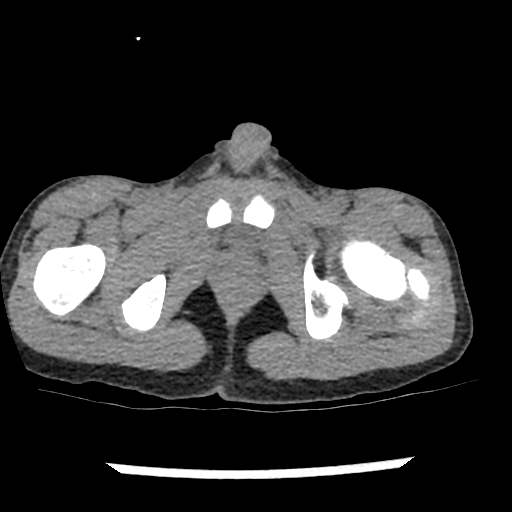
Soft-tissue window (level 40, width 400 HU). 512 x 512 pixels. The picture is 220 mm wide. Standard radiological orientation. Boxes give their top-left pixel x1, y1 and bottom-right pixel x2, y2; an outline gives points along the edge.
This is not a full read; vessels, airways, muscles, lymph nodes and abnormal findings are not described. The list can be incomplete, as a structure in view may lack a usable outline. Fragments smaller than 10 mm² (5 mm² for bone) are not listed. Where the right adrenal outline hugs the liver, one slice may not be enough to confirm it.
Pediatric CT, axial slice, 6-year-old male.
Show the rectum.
Outline [236, 282, 248, 282, 255, 288, 257, 292, 257, 299, 252, 305, 244, 308, 234, 308, 228, 307, 222, 302, 220, 298, 221, 289, 226, 284].
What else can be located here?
Urinary bladder: outline [235, 224, 241, 226, 251, 226, 256, 228, 261, 234, 261, 244, 254, 244, 239, 240, 225, 241, 224, 232, 229, 227]
Prostate: outline [231, 245, 246, 245, 253, 250, 260, 264, 260, 271, 256, 276, 248, 279, 228, 279, 220, 277, 216, 273, 214, 266, 215, 254, 221, 250, 228, 248]
Right proximal femur: outline [81, 244, 93, 244, 103, 252, 105, 256, 103, 276, 75, 308, 64, 315, 53, 314, 34, 292, 33, 279, 36, 268, 47, 251]
Left proximal femur: outline [355, 240, 371, 241, 377, 244, 399, 259, 406, 270, 419, 269, 429, 283, 430, 290, 427, 298, 424, 300, 417, 297, 408, 285, 404, 294, 393, 301, 380, 299, 356, 286, 346, 275, 340, 257, 342, 248]
Other bones: outline [157, 275, 163, 275, 165, 278, 165, 291, 160, 315, 154, 325, 146, 330, 133, 328, 125, 320, 122, 304, 142, 284, 148, 282]; x1=206 y1=199 x2=231 y2=227; outline [256, 196, 260, 196, 273, 209, 273, 218, 271, 223, 264, 228, 247, 223, 243, 220, 245, 209]; outline [311, 255, 311, 265, 316, 277, 322, 281, 327, 280, 337, 286, 347, 298, 347, 303, 343, 304, 341, 308, 341, 323, 338, 329, 329, 337, 321, 339, 314, 338, 309, 334, 305, 321, 303, 274, 308, 258]
Skin surface: outline [242, 126, 263, 129, 295, 167, 318, 182, 339, 188, 389, 188, 414, 196, 429, 206, 451, 237, 469, 302, 471, 335, 463, 352, 450, 365, 398, 389, 299, 405, 254, 405, 213, 398, 160, 399, 108, 385, 64, 383, 44, 377, 30, 368, 1, 306, 4, 299, 0, 272, 1, 242, 26, 207, 49, 186, 76, 176, 105, 174, 143, 181, 172, 176]